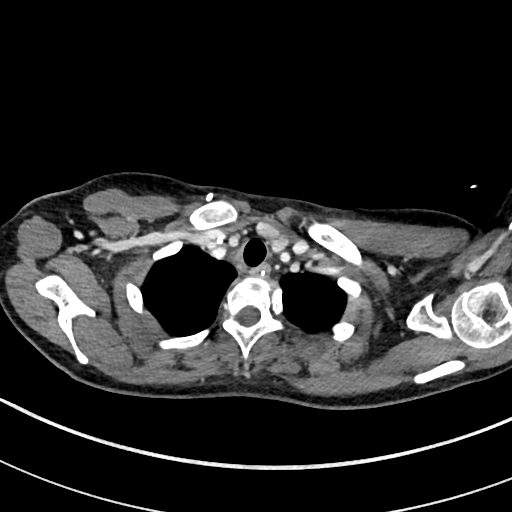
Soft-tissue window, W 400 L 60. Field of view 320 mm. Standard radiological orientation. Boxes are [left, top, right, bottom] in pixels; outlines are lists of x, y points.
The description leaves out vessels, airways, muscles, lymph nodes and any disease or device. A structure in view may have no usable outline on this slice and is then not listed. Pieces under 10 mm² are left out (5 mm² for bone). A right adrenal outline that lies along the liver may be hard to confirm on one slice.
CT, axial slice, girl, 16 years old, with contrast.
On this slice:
Right lung: outline 188,246 226,262 233,267 235,276 225,289 213,320 206,327 188,335 174,335 166,330 146,306 142,287 157,262 174,256. The spinal canal is at outline 247,306 254,306 258,308 260,312 260,317 258,321 250,326 244,326 240,324 237,317 239,311. The esophagus is at [249, 262, 271, 277]. Left lung: outline 287,274 317,274 334,283 345,295 345,304 339,318 329,327 315,331 307,331 292,322 284,312 280,283. Skeleton: outline 48,276 57,276 63,280 78,299 94,312 93,316 87,314 77,314 71,319 71,331 75,344 87,358 86,363 82,363 78,359 69,338 58,323 58,305 52,299 43,296 36,287 36,283 38,281; outline 129,283 134,285 141,294 142,303 140,312 136,311 130,305 128,300 126,286; outline 175,241 180,241 182,243 181,247 175,253 154,259 154,253 159,250 163,250 169,244; outline 204,330 207,331 207,334 199,343 193,346 188,346 185,348 164,348 160,344 164,340 192,336; outline 217,201 222,201 229,204 236,212 235,219 233,221 229,221 227,223 212,228 204,230 196,229 190,221 190,216 195,210 203,205; outline 249,277 260,278 269,284 268,295 271,301 274,291 278,288 281,290 281,310 276,313 272,303 269,304 269,313 273,319 281,324 281,327 262,334 252,344 247,356 244,357 237,340 224,328 223,323 232,315 228,309 228,294 240,282 with a hole 247,304 254,305 261,313 260,320 250,327 241,326 231,317; outline 314,224 329,225 344,235 357,248 361,262 357,264 318,243 309,234 308,231 310,227; outline 342,322 350,324 353,327 353,331 349,337 340,341 334,338 335,333 333,328 337,324; outline 341,277 345,277 358,284 360,291 356,297 348,293 338,284 338,279; outline 429,295 432,295 432,312 438,317 444,317 447,321 451,332 451,336 448,338 438,337 428,331 412,329 408,326 406,322 414,306; outline 452,360 462,362 464,365 463,367 451,373 430,379 422,383 419,383 414,379 418,374 427,372 437,366; outline 493,282 497,282 503,287 510,305 510,334 495,345 474,347 465,342 455,331 452,323 452,308 464,292. Outer skin contour at outline 116,172 148,172 196,185 294,198 340,209 425,208 474,223 488,220 510,193 511,368 444,393 369,409 317,409 249,396 197,399 139,397 105,391 77,381 47,359 1,312 0,226 35,198.